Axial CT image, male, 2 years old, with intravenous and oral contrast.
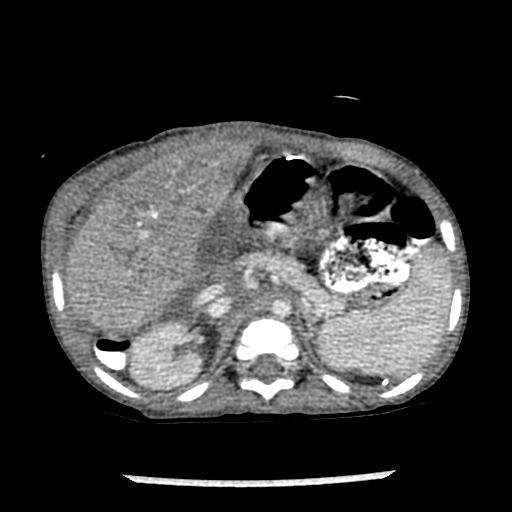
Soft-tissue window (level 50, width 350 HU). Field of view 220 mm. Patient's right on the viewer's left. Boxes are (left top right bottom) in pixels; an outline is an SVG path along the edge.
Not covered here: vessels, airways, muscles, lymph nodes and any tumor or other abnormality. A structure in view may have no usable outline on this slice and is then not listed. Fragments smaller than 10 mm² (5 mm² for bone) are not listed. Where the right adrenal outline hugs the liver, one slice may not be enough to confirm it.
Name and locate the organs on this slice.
- Liver: outline M228 137H253L257 138L258 144L237 171L199 240L192 268L177 284L165 305L150 319L126 333H104L85 326L71 310L66 294L68 250L85 219L122 180L156 156L197 142Z
- Large intestine: (92 336 133 370); outline M342 161L359 162L387 176L422 198L435 217L434 239L414 256L403 289L383 303L359 305L333 293L320 281L312 259L308 244L310 215L330 167Z
- Right kidney: outline M176 319L189 328L193 339L180 345L174 355L177 357L186 353H198L202 359L201 370L190 382L168 390H153L138 384L129 371L130 355L136 338L153 325Z
- Stomach: outline M286 150L308 154L327 166L307 217L303 246L295 254L264 249L250 241L239 229L230 207L232 191L255 157L264 152Z
- Pancreas: outline M260 251L281 252L300 261L306 265L312 277L327 292L341 301L346 308L339 312L328 311L301 295L274 272L252 267L238 269L233 267L234 260L238 256Z
- Spinal canal: (252 354 281 380)
- Left adrenal gland: outline M302 311L317 316L323 320L311 322L315 341L314 344L311 342L307 325L301 313Z
- Left kidney: (315 347 348 371)
- Spleen: outline M430 245L437 248L449 264V310L439 341L425 359L408 372L385 379L348 367L319 344L316 339L318 330L334 316L381 306L397 297L408 285L416 257Z
- Bones: (53 274 63 309); outline M96 368L100 369L122 386L136 394V396L133 397L127 395L108 385L97 374L95 370Z; (179 383 207 400); (237 319 297 360); outline M278 379L290 380L293 384L289 388L279 389L267 399L259 392L253 389L243 388L241 386V383L243 381L257 380L266 385H269Z; (323 375 348 392); (382 374 421 397); (440 222 454 250); (449 290 461 329)
- Skin surface: outline M228 120L269 122L373 142L414 163L441 193L457 221L465 246L469 268V307L459 346L443 374L428 389L404 403L355 417L328 419L306 415L245 414L178 423L151 417L109 399L70 362L50 324L40 267L42 224L54 193L71 174L110 150L172 128Z